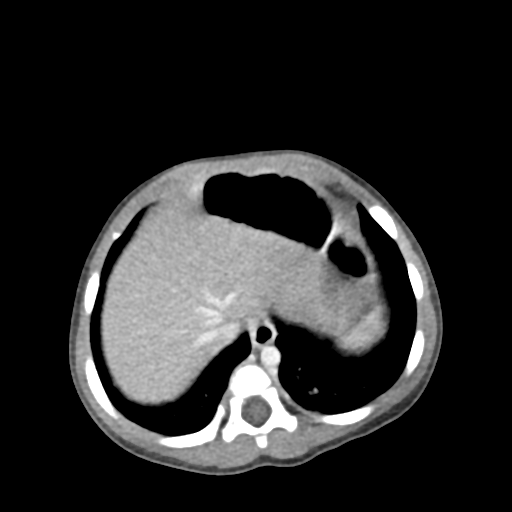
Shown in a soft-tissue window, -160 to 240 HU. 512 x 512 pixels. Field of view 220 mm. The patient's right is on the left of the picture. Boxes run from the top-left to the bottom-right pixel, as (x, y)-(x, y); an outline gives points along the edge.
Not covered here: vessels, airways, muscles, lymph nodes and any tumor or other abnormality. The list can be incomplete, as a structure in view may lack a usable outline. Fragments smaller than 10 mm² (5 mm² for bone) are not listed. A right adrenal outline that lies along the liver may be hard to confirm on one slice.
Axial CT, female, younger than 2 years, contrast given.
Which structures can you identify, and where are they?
- Spinal canal: outline (251, 396) (260, 396) (267, 403) (269, 408) (269, 414) (262, 423) (253, 424) (246, 420) (243, 416) (242, 403) (244, 400)
- Right lung: outline (242, 337) (246, 338) (249, 351) (229, 371) (225, 387) (210, 419) (194, 431) (165, 433) (130, 418) (112, 400) (98, 364) (99, 361) (109, 387) (122, 401) (133, 408) (150, 413) (163, 413) (176, 408) (192, 392) (212, 363); (107, 238)-(125, 267); about 7.1 cm² on this slice
- Left lung: outline (362, 210) (393, 241) (403, 261) (415, 304) (413, 336) (405, 362) (388, 387) (356, 407) (330, 412) (315, 403) (315, 398) (322, 393) (315, 384) (305, 390) (308, 397) (305, 401) (295, 398) (284, 386) (280, 379) (283, 354) (276, 341) (283, 330) (292, 330) (327, 358) (340, 364) (366, 361) (388, 342) (394, 307) (382, 263) (372, 258) (375, 250) (362, 226); about 16.3 cm² on this slice
- Esophagus: outline (256, 317) (264, 317) (268, 319) (275, 329) (275, 337) (273, 341) (270, 344) (260, 348) (256, 348) (252, 345) (252, 339) (248, 329) (250, 321); about 1.3 cm² on this slice
- Liver: outline (154, 206) (184, 210) (286, 240) (311, 251) (321, 262) (323, 284) (335, 317) (333, 334) (330, 336) (272, 312) (262, 311) (250, 316) (236, 335) (173, 399) (141, 403) (127, 397) (114, 380) (106, 361) (101, 337) (102, 309) (108, 281) (121, 253); about 52.3 cm² on this slice
- Spleen: outline (378, 304) (381, 306) (382, 311) (382, 327) (378, 336) (367, 346) (354, 351) (342, 347) (339, 342) (339, 339) (353, 328); about 2.1 cm² on this slice
- Stomach: outline (326, 275) (331, 275) (351, 283) (359, 293) (363, 304) (359, 319) (339, 337) (336, 336) (338, 320) (327, 290) (325, 282); about 2.7 cm² on this slice
- Large intestine: outline (229, 169) (250, 172) (280, 170) (302, 176) (320, 186) (338, 205) (348, 229) (363, 246) (372, 267) (371, 275) (363, 281) (346, 279) (329, 270) (318, 253) (297, 241) (204, 214) (199, 200) (202, 180) (214, 172); about 18.4 cm² on this slice
- Skeleton: (84, 273)-(98, 313); outline (89, 358) (93, 363) (101, 386) (116, 417) (108, 413) (100, 405) (90, 389) (85, 370) (86, 361); outline (220, 405) (223, 407) (224, 411) (219, 420) (215, 435) (212, 439) (201, 444) (186, 447) (173, 447) (160, 442) (161, 439) (184, 436) (202, 430) (215, 418); outline (246, 365) (256, 366) (267, 375) (270, 380) (268, 386) (275, 388) (284, 410) (290, 416) (295, 417) (297, 423) (292, 431) (279, 426) (272, 428) (265, 434) (267, 443) (264, 447) (260, 447) (256, 441) (258, 436) (263, 435) (262, 433) (249, 434) (243, 432) (237, 434) (230, 441) (226, 441) (222, 436) (222, 431) (230, 418) (230, 400) (234, 396) (230, 388) (232, 378) (240, 368) with a hole (252, 394) (260, 394) (272, 408) (270, 417) (260, 428) (253, 427) (244, 421) (240, 415) (243, 399); (322, 407)-(370, 424); (369, 206)-(397, 238); (407, 330)-(423, 372); (408, 263)-(423, 299)
- Outer skin contour: outline (264, 150) (299, 150) (336, 162) (362, 178) (395, 211) (415, 239) (437, 292) (441, 310) (441, 343) (435, 365) (421, 394) (398, 417) (302, 463) (227, 475) (198, 473) (155, 463) (113, 441) (92, 418) (78, 394) (70, 369) (70, 328) (80, 277) (108, 219) (143, 182) (167, 168) (190, 160)